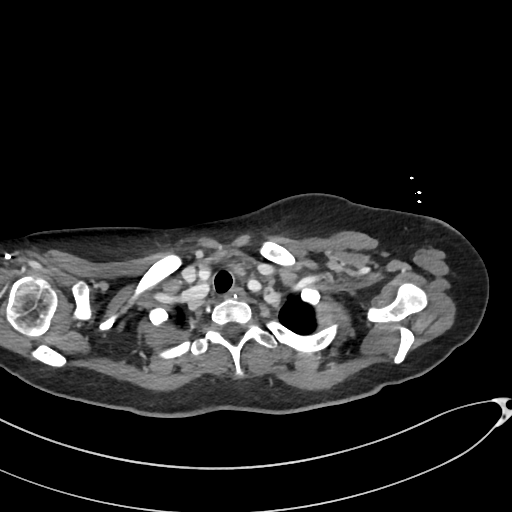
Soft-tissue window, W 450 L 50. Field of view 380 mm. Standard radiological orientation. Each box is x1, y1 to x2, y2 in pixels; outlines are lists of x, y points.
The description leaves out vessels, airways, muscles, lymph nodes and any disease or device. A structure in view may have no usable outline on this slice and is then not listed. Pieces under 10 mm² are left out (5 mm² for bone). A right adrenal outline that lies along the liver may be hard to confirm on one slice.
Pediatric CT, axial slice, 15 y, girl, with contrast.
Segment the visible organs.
Spinal canal: x1=222 y1=322 x2=241 y2=339
Right lung: x1=178 y1=314 x2=182 y2=320
Left lung: x1=279 y1=296 x2=315 y2=333; 5.4 cm²
Esophagus: x1=223 y1=286 x2=247 y2=300; 1.4 cm²
Bones: x1=6 y1=276 x2=57 y2=336; outline [41, 345, 45, 345, 58, 353, 65, 359, 65, 362, 62, 365, 56, 366, 45, 363, 36, 358, 33, 355, 33, 352]; x1=72 y1=282 x2=90 y2=319; x1=100 y1=316 x2=114 y2=329; outline [168, 255, 174, 255, 178, 257, 180, 260, 179, 266, 152, 286, 136, 294, 136, 289, 144, 274, 157, 261]; x1=149 y1=308 x2=167 y2=325; outline [186, 341, 189, 343, 189, 347, 182, 354, 169, 358, 166, 358, 161, 355, 163, 352, 174, 348]; outline [251, 326, 256, 326, 264, 332, 259, 334, 260, 339, 271, 347, 261, 344, 253, 337, 247, 339, 239, 350, 239, 368, 241, 373, 238, 373, 236, 370, 236, 366, 231, 352, 220, 343, 213, 342, 210, 339, 207, 339, 206, 348, 204, 351, 197, 354, 194, 354, 191, 351, 191, 347, 194, 341, 197, 339, 203, 339, 209, 331, 217, 332, 232, 346, 237, 346]; x1=212 y1=300 x2=251 y2=324; x1=260 y1=241 x2=294 y2=265; outline [271, 322, 277, 322, 299, 336, 310, 336, 333, 325, 335, 325, 336, 328, 333, 338, 325, 347, 311, 352, 302, 352, 285, 343, 282, 343, 268, 327, 267, 325]; x1=301 y1=288 x2=320 y2=304; outline [405, 283, 413, 284, 425, 294, 426, 303, 424, 307, 419, 311, 411, 313, 397, 321, 390, 320, 378, 322, 370, 320, 368, 318, 368, 312, 370, 309, 379, 309, 392, 303, 398, 294, 400, 286]; outline [402, 327, 409, 330, 412, 333, 414, 340, 403, 359, 397, 363, 394, 361, 394, 358, 400, 346, 400, 328]
Skin surface: outline [308, 193, 329, 194, 373, 208, 428, 216, 460, 233, 483, 262, 489, 287, 483, 316, 472, 335, 419, 377, 353, 401, 295, 413, 223, 409, 184, 417, 141, 415, 60, 397, 1, 369, 1, 238, 74, 228, 179, 228, 240, 216, 278, 200]